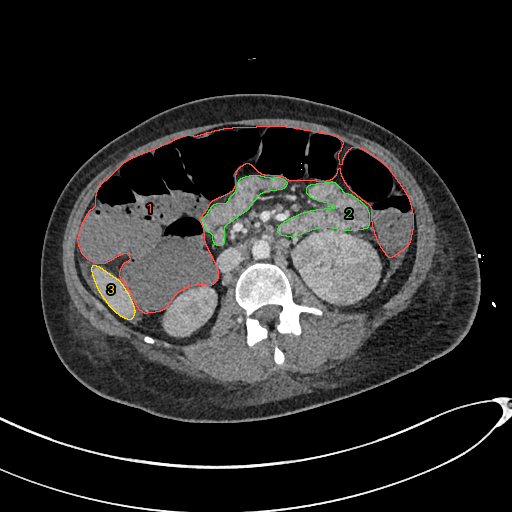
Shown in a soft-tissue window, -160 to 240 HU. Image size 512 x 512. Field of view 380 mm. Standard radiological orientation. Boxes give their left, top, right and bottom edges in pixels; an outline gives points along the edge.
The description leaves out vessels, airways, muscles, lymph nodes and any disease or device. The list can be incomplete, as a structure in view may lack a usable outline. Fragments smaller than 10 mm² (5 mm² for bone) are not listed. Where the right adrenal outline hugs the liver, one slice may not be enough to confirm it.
Axial CT image, female, 15 years old, with contrast.
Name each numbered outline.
1: large bowel
2: small bowel
3: liver
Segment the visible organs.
| Organ or tissue | Where |
|---|---|
| Liver | outline (92, 265) (99, 266) (118, 279) (123, 285) (133, 303) (135, 310) (134, 315) (131, 319) (127, 319) (120, 316) (108, 305) (96, 286) (91, 271) |
| Small bowel | outline (249, 175) (260, 175) (271, 178) (280, 177) (284, 179) (287, 184) (282, 189) (261, 193) (246, 211) (224, 227) (224, 242) (222, 245) (216, 245) (212, 240) (212, 235) (206, 231) (202, 218) (213, 204) (225, 203) (235, 191) (238, 180); outline (331, 181) (367, 207) (369, 212) (369, 225) (367, 228) (344, 230) (320, 227) (294, 237) (281, 235) (277, 232) (278, 226) (293, 216) (310, 210) (333, 208) (333, 205) (314, 199) (306, 193) (306, 187) (310, 184) |
| Large bowel | outline (256, 126) (286, 126) (333, 134) (343, 141) (338, 154) (340, 164) (351, 147) (362, 148) (381, 160) (409, 198) (413, 213) (409, 244) (392, 257) (385, 254) (374, 234) (370, 206) (349, 189) (339, 168) (336, 175) (326, 181) (288, 180) (282, 176) (261, 174) (246, 163) (236, 172) (233, 190) (213, 200) (200, 218) (205, 243) (218, 270) (217, 280) (211, 285) (196, 284) (179, 291) (160, 311) (142, 312) (119, 276) (120, 268) (129, 256) (123, 253) (105, 263) (95, 263) (87, 259) (78, 246) (81, 224) (95, 205) (98, 187) (126, 160) (181, 136) |
| Right kidney | left=162, top=286, right=217, bottom=336 |
| Left kidney | outline (324, 229) (338, 230) (361, 238) (370, 243) (379, 256) (381, 271) (377, 283) (363, 298) (348, 305) (335, 305) (319, 296) (304, 281) (292, 261) (291, 250) (309, 234) |
| Bone | left=145, top=337, right=153, bottom=342; outline (254, 264) (270, 264) (279, 268) (289, 283) (292, 301) (298, 306) (315, 308) (321, 312) (318, 314) (301, 311) (298, 314) (299, 334) (292, 332) (282, 333) (278, 330) (279, 315) (283, 309) (280, 304) (267, 302) (248, 314) (237, 302) (236, 287) (238, 280); left=246, top=319, right=267, bottom=346; left=274, top=348, right=284, bottom=364 |
| Body surface (skin) | outline (232, 94) (289, 96) (351, 112) (396, 135) (432, 167) (465, 220) (479, 262) (477, 310) (468, 331) (452, 349) (409, 373) (356, 395) (289, 415) (232, 423) (180, 421) (154, 415) (99, 395) (68, 370) (50, 339) (40, 291) (44, 238) (62, 191) (89, 158) (145, 120) (188, 102) |